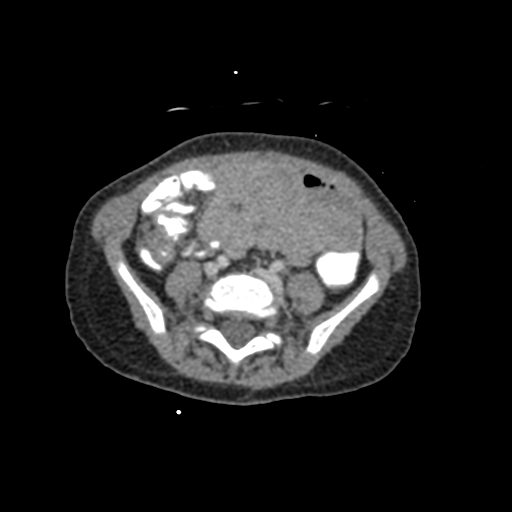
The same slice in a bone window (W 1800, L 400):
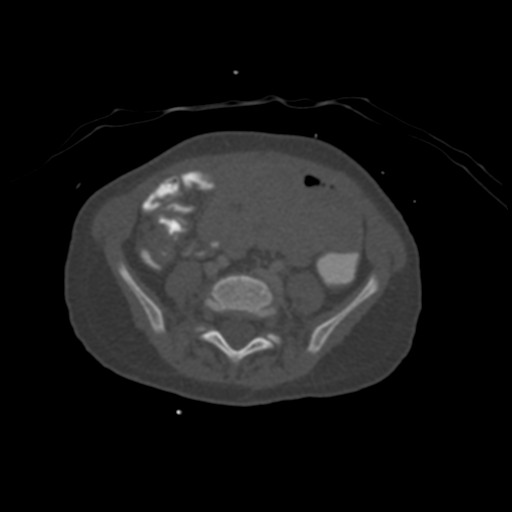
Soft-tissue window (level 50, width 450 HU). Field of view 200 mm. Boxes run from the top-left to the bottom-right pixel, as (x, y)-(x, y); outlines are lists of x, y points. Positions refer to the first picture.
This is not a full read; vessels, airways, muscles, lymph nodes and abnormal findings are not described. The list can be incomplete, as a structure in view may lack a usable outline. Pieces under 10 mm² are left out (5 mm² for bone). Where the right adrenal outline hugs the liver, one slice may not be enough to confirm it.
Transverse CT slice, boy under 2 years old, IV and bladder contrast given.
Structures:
The large intestine is at (135, 220)-(175, 272); (314, 250)-(361, 291). Small intestine: outline (240, 159) (289, 162) (335, 182) (353, 198) (361, 212) (364, 228) (361, 248) (323, 249) (307, 267) (294, 267) (280, 253) (255, 247) (250, 247) (242, 259) (230, 259) (221, 252) (205, 259) (188, 258) (140, 215) (140, 202) (165, 176). Bones at outline (121, 262) (126, 267) (126, 269) (142, 291) (161, 310) (164, 331) (157, 333) (152, 328) (143, 306) (118, 271) (118, 266); outline (201, 323) (215, 328) (223, 336) (229, 345) (235, 350) (242, 348) (255, 337) (265, 337) (269, 333) (276, 335) (280, 340) (279, 343) (274, 343) (272, 347) (255, 351) (235, 362) (232, 361) (211, 342) (204, 339) (199, 339) (197, 337) (197, 335) (192, 331) (192, 328) (194, 325); (205, 274)-(275, 316); outline (372, 275) (375, 276) (377, 280) (377, 290) (358, 304) (335, 326) (318, 351) (315, 353) (309, 352) (307, 348) (310, 342) (312, 332) (316, 326) (329, 319) (349, 304) (362, 290). Skin surface at outline (228, 131) (306, 137) (331, 145) (353, 159) (378, 184) (400, 214) (416, 250) (420, 299) (407, 350) (379, 380) (337, 394) (256, 404) (212, 402) (128, 378) (98, 360) (81, 341) (69, 313) (65, 280) (73, 230) (85, 204) (112, 181) (168, 149) (200, 135).